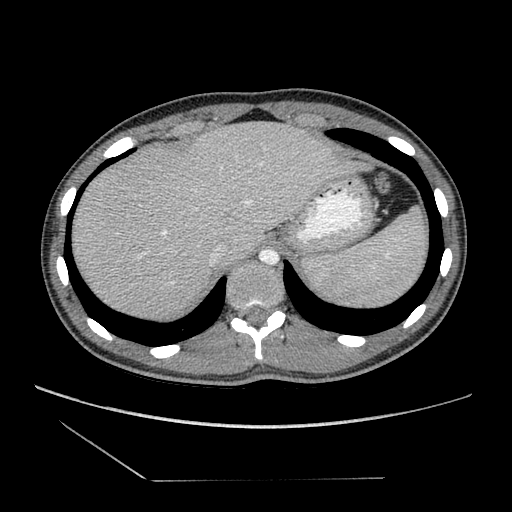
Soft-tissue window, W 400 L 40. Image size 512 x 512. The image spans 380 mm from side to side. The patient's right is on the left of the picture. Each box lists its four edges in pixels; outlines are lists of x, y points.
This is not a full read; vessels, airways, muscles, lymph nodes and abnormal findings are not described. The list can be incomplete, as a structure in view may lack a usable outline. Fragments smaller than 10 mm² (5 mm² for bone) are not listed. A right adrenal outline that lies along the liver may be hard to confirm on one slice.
Axial CT, 15 y, male, IV and oral contrast given.
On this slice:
- Spinal canal: left=246, top=305, right=266, bottom=325
- Right lung: outline (67, 243) (83, 283) (102, 304) (115, 312) (146, 322) (169, 324) (181, 320) (194, 311) (220, 279) (223, 279) (225, 294) (221, 310) (214, 321) (203, 330) (165, 345) (146, 345) (121, 337) (91, 317) (84, 308) (70, 280) (64, 258) (64, 247)
- Left lung: outline (338, 128) (370, 134) (412, 158) (431, 189) (441, 222) (443, 251) (439, 270) (425, 298) (398, 323) (365, 335) (324, 329) (305, 318) (286, 290) (284, 264) (289, 263) (303, 285) (327, 304) (354, 310) (383, 308) (409, 292) (422, 275) (430, 251) (430, 220) (422, 194) (408, 175) (370, 151) (328, 134)
- Liver: outline (246, 122) (276, 122) (300, 128) (317, 137) (343, 160) (368, 164) (373, 169) (347, 173) (321, 185) (294, 214) (272, 228) (247, 257) (221, 272) (198, 302) (181, 317) (157, 321) (125, 313) (105, 303) (80, 273) (71, 241) (77, 206) (93, 179) (107, 168) (152, 146) (188, 148) (209, 130)
- Spleen: outline (415, 205) (419, 206) (423, 217) (424, 259) (413, 283) (397, 299) (377, 307) (338, 305) (320, 295) (308, 281) (301, 266) (303, 257) (354, 246)
- Stomach: outline (351, 176) (361, 177) (371, 196) (376, 222) (368, 235) (346, 245) (308, 253) (292, 251) (278, 240) (276, 231) (295, 217) (317, 192) (332, 182)
- Large intestine: left=373, top=171, right=390, bottom=193
- Bones: left=56, top=257, right=68, bottom=284; left=60, top=188, right=75, bottom=214; outline (88, 319) (95, 321) (103, 327) (111, 336) (111, 339) (106, 339) (93, 331) (88, 325); outline (125, 137) (128, 137) (132, 141) (132, 145) (130, 147) (117, 155) (110, 157) (106, 157) (104, 155) (106, 150) (111, 145); left=151, top=345, right=179, bottom=358; outline (276, 311) (280, 311) (285, 315) (283, 322) (260, 340) (261, 359) (259, 359) (255, 356) (255, 342) (252, 337) (249, 334) (236, 331) (232, 327) (231, 321) (234, 318) (239, 318) (243, 320) (248, 327) (250, 326) (259, 331) (261, 328) (267, 325) (267, 319); left=338, top=335, right=364, bottom=347; outline (392, 136) (400, 138) (407, 142) (414, 149) (413, 154) (410, 155) (394, 146) (389, 140); outline (422, 304) (425, 306) (423, 313) (412, 324) (407, 327) (404, 327) (404, 323) (411, 313); left=434, top=189, right=448, bottom=216; left=440, top=249, right=452, bottom=275
- Skin surface: outline (284, 88) (334, 92) (385, 111) (415, 133) (451, 177) (463, 207) (467, 249) (459, 287) (439, 324) (420, 343) (394, 360) (366, 373) (325, 383) (263, 379) (231, 387) (182, 385) (127, 373) (92, 355) (60, 320) (42, 273) (40, 246) (44, 220) (52, 196) (65, 174) (107, 131) (154, 106) (209, 92) (263, 92)